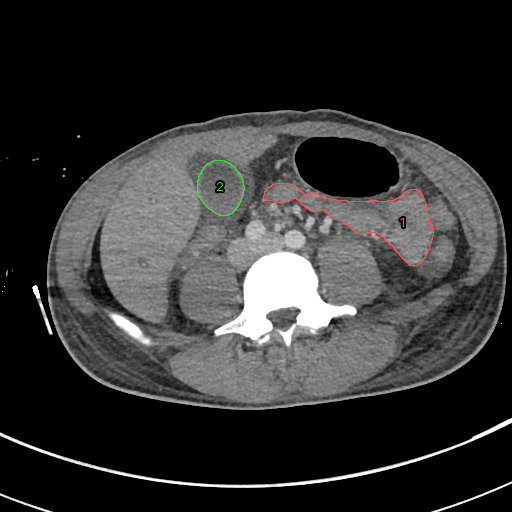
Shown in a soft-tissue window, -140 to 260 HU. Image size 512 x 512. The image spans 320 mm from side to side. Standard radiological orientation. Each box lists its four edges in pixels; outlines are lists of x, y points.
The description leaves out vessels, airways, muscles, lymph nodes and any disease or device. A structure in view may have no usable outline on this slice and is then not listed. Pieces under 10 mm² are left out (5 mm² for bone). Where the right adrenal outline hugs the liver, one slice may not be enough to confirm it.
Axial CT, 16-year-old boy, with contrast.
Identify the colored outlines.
1: small intestine
2: gallbladder
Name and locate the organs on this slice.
Liver: outline (265, 134) (274, 136) (276, 141) (245, 163) (234, 163) (206, 150) (198, 150) (187, 159) (187, 171) (199, 202) (199, 215) (168, 273) (165, 316) (161, 321) (153, 322) (128, 310) (112, 293) (101, 261) (104, 223) (128, 179) (151, 159) (183, 146)
Large intestine: left=187, top=224, right=227, bottom=258; left=428, top=195, right=457, bottom=231; left=432, top=234, right=455, bottom=272
Gallbladder: left=197, top=160, right=244, bottom=215
Duodenum: outline (258, 207) (263, 207) (272, 214) (277, 216) (290, 216) (294, 220) (291, 223) (264, 223) (264, 221) (261, 218) (252, 218) (254, 210)
Small intestine: outline (275, 183) (293, 184) (305, 194) (314, 192) (326, 198) (348, 201) (393, 200) (407, 190) (419, 190) (433, 229) (429, 249) (420, 263) (409, 265) (377, 233) (357, 233) (324, 210) (311, 211) (295, 198) (282, 202) (265, 200) (265, 189)
Stomach: outline (314, 135) (356, 137) (386, 146) (397, 155) (401, 163) (400, 184) (392, 191) (374, 198) (336, 198) (318, 193) (297, 176) (292, 162) (292, 152) (297, 144)
Bones: outline (114, 315) (120, 316) (136, 326) (139, 329) (142, 337) (147, 341) (144, 342) (131, 335) (125, 329) (117, 324) (113, 318); outline (275, 252) (290, 252) (307, 260) (317, 278) (316, 291) (320, 298) (334, 306) (351, 306) (355, 312) (335, 315) (326, 325) (312, 331) (307, 326) (296, 324) (300, 312) (297, 307) (281, 307) (266, 315) (271, 329) (265, 341) (260, 342) (234, 331) (218, 334) (216, 331) (219, 328) (234, 320) (243, 310) (244, 281) (252, 265) (263, 256); left=282, top=327, right=293, bottom=344
Skin surface: outline (312, 109) (346, 112) (426, 138) (464, 160) (487, 184) (501, 213) (510, 266) (499, 317) (483, 346) (456, 370) (423, 385) (378, 395) (273, 409) (224, 409) (151, 399) (114, 389) (89, 375) (72, 358) (59, 337) (47, 287) (52, 235) (62, 211) (77, 189) (116, 156) (170, 128) (229, 114)